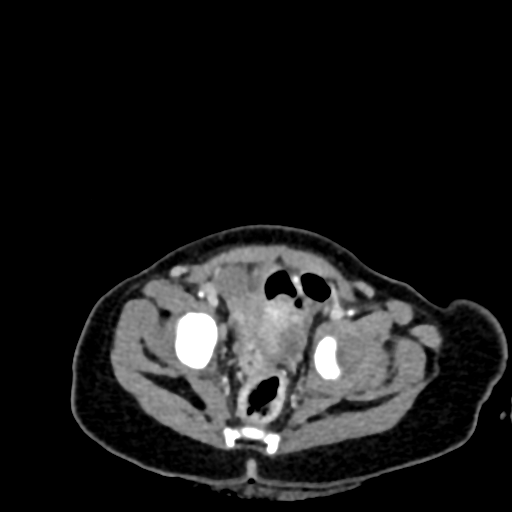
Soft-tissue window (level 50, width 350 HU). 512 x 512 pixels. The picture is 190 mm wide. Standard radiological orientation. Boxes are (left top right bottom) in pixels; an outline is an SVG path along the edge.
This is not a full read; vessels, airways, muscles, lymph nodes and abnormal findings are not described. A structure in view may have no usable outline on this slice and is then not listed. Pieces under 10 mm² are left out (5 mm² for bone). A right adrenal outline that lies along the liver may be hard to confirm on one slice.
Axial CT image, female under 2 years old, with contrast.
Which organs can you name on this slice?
Small intestine, large intestine, rectum and gonads (ovaries).
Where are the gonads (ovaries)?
At (214 265 247 297); (280 323 306 355).
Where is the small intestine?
Outline M264 262L321 274L331 289V299L316 312L309 332L303 325L293 321L281 328L278 342L285 356V368L269 367L260 349L257 337L258 294L249 289L243 295L242 317L237 329L225 304L228 299L245 291L254 264Z.
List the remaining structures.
Large intestine: (239 291 265 378)
Rectum: (235 368 287 425)
Skeleton: (175 312 217 368); (224 427 278 453); (314 336 339 378)
Outer skin contour: outline M244 224H284L316 232L334 240L377 270L407 284L436 305L464 300L488 310L510 339L511 355L502 376L482 405L471 434L455 449L430 461L379 475L345 479L323 487H273L242 481L202 483L160 475L109 452L91 439L74 416L70 381L76 344L95 304L113 286L179 246Z